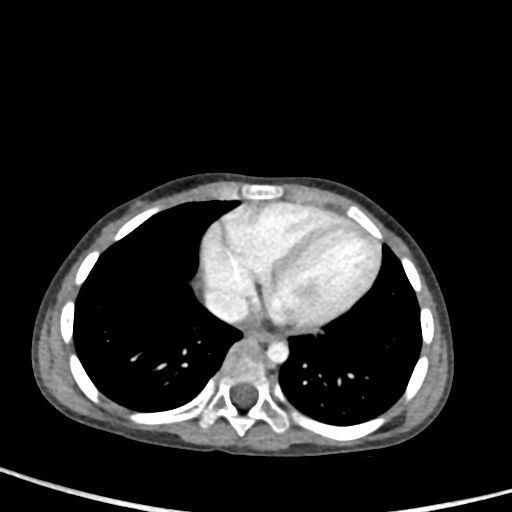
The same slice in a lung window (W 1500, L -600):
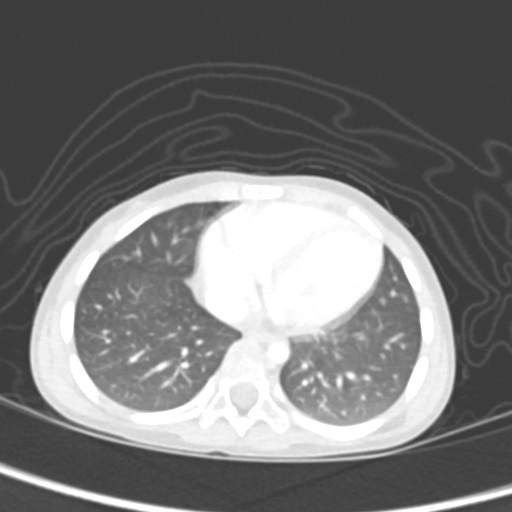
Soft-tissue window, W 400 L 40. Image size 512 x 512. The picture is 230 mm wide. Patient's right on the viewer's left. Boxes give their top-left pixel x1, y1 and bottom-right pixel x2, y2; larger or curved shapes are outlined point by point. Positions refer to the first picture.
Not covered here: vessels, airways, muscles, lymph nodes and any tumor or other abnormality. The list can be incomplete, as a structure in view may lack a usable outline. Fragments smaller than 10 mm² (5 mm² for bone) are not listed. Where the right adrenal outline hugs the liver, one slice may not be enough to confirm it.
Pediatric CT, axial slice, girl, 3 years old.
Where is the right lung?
Outline [193, 202, 226, 202, 227, 205, 208, 221, 200, 233, 194, 267, 184, 281, 195, 301, 214, 318, 239, 332, 240, 337, 229, 344, 219, 366, 188, 401, 168, 409, 135, 409, 108, 396, 82, 364, 74, 339, 76, 301, 92, 269, 107, 250, 153, 216] with a hole [141, 349, 144, 352, 130, 364, 127, 359] with a hole [182, 359, 190, 364, 184, 371, 186, 375, 180, 373, 169, 386, 161, 388] with a hole [166, 360, 170, 362, 166, 368, 146, 378, 143, 376].
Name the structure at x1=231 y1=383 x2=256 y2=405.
Spinal canal.
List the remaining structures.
- Left lung: outline [386, 247, 401, 265, 419, 309, 421, 343, 417, 358, 401, 394, 387, 408, 353, 423, 324, 421, 300, 409, 288, 398, 280, 384, 280, 371, 290, 357, 291, 342, 324, 339, 356, 310, 374, 288]
- Heart: outline [257, 200, 297, 202, 325, 208, 346, 216, 372, 235, 381, 245, 381, 260, 377, 274, 365, 293, 337, 317, 300, 333, 230, 323, 212, 313, 204, 305, 198, 290, 201, 240, 207, 229, 223, 215]
- Esophagus: x1=246 y1=331 x2=278 y2=345
- Right nipple region: outline [141, 199, 152, 200, 134, 208, 124, 215, 131, 204]
- Bones: x1=60 y1=304 x2=73 y2=339; outline [73, 357, 78, 360, 94, 386, 97, 393, 95, 399, 90, 398, 82, 390, 74, 378, 70, 366, 70, 361]; x1=76 y1=253 x2=97 y2=282; outline [149, 210, 152, 210, 152, 213, 138, 225, 125, 235, 121, 237, 117, 236, 120, 229, 127, 222, 139, 214]; outline [209, 383, 213, 385, 213, 390, 205, 406, 207, 407, 213, 401, 220, 386, 225, 383, 228, 386, 229, 399, 235, 409, 235, 415, 242, 419, 248, 416, 257, 403, 258, 387, 265, 385, 271, 400, 285, 416, 285, 428, 279, 431, 266, 420, 258, 418, 242, 433, 239, 433, 229, 419, 223, 415, 217, 415, 209, 424, 204, 425, 203, 411, 186, 419, 167, 423, 142, 423, 134, 418, 138, 414, 164, 412, 181, 407, 196, 398]; x1=243 y1=186 x2=279 y2=199; x1=278 y1=392 x2=284 y2=400; outline [296, 415, 299, 415, 308, 420, 330, 426, 354, 426, 373, 420, 379, 420, 380, 423, 372, 431, 360, 437, 354, 439, 334, 439, 303, 426, 296, 419]; x1=349 y1=207 x2=379 y2=236; x1=403 y1=260 x2=419 y2=288; x1=407 y1=359 x2=427 y2=396; x1=421 y1=310 x2=433 y2=341
- Skin surface: outline [204, 173, 330, 180, 360, 192, 404, 228, 435, 276, 445, 303, 453, 346, 453, 376, 449, 393, 438, 414, 425, 428, 402, 442, 378, 449, 300, 460, 251, 459, 140, 445, 74, 421, 46, 398, 34, 375, 32, 336, 44, 294, 61, 264, 90, 228, 116, 207, 167, 182]